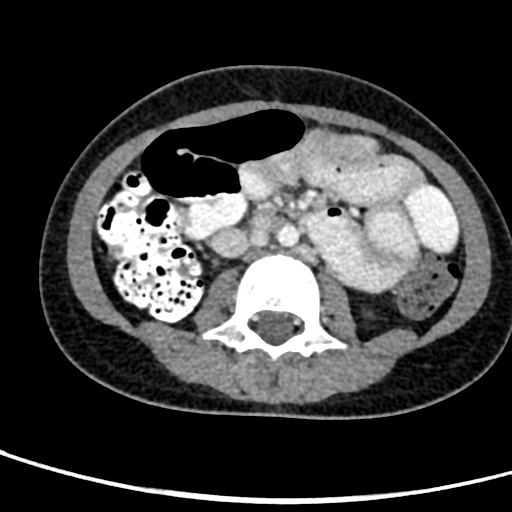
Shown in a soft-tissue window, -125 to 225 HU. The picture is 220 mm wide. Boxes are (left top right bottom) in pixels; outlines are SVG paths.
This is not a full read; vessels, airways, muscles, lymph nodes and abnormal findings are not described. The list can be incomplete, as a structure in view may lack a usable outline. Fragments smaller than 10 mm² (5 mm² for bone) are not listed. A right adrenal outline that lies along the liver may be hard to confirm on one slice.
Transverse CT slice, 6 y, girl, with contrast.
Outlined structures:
Small intestine: outline M266 107L294 112L310 128L369 136L378 142L383 153L391 152L411 160L423 172L425 179L437 186L449 200L459 228L455 246L444 252L420 243V254L415 263L386 291L369 292L350 287L327 269L300 220L310 212L336 205L363 226L366 210L331 191L313 187L303 179L297 187L285 185L262 200H248L247 210L239 222L202 238L187 239L179 210L189 206L152 189L138 165L140 152L163 130L205 124Z; (270 215 283 226); 58.2 cm². Large intestine: outline M134 171L143 175L153 192L171 203L179 220L181 238L201 264L203 293L193 309L174 322L163 321L122 296L114 281L117 264L101 252L98 244V213L121 190L123 176Z; outline M427 252H438L446 259L456 262L461 273L452 294L427 317L413 320L402 315L398 309L397 283Z; 24.6 cm². Left kidney at (363 308 375 319). Bones at outline M279 254L298 260L309 269L317 285L318 324L345 347L314 350L308 356L298 351H287L273 358L261 348L240 352L217 338H204L205 333L221 326L234 315L238 289L249 267L262 258Z with a hole M261 309L292 312L305 322V329L280 346H271L246 324L247 319Z. Skin surface at outline M244 64L324 68L380 86L412 105L438 126L480 174L510 221L511 336L510 346L469 386L427 407L378 418L300 419L202 414L149 405L112 391L78 369L59 348L42 309L38 270L48 213L68 170L110 121L145 95L189 74Z.